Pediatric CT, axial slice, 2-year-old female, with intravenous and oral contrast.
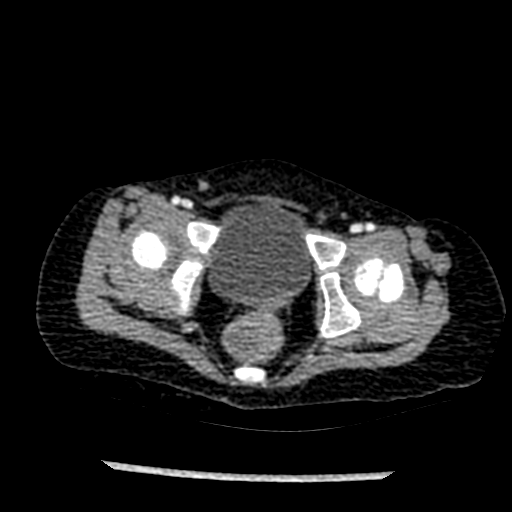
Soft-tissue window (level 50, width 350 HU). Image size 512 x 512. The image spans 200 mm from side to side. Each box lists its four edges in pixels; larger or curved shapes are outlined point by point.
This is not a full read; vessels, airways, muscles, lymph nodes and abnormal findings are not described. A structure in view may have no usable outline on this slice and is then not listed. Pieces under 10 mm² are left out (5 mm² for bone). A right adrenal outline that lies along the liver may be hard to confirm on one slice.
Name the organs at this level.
Right femoral head, urinary bladder, rectum and left femoral head.
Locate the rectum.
Outline (250, 312) (271, 313) (281, 323) (283, 341) (276, 353) (263, 363) (238, 361) (227, 352) (222, 343) (222, 334) (226, 326) (236, 318); 3.9 cm².
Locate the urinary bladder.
Outline (254, 204) (276, 206) (297, 214) (304, 222) (311, 275) (301, 291) (277, 303) (241, 303) (222, 297) (209, 287) (210, 253) (224, 213); 13.2 cm².
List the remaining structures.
Right femoral head: left=133, top=233, right=165, bottom=266; 1.3 cm²
Left femoral head: left=355, top=258, right=403, bottom=300; 2.6 cm²
Other bones: outline (184, 261) (197, 262) (201, 266) (199, 275) (191, 284) (188, 296) (189, 298) (185, 303) (184, 309) (182, 307) (184, 301) (174, 288) (172, 283) (172, 278) (174, 274); left=187, top=222, right=217, bottom=253; left=235, top=367, right=263, bottom=381; left=306, top=234, right=345, bottom=269; outline (333, 272) (335, 272) (339, 277) (339, 287) (346, 300) (359, 313) (360, 322) (356, 327) (348, 331) (327, 337) (322, 334) (321, 330) (326, 310) (326, 298) (324, 290) (320, 284) (320, 279) (325, 274)
Skin surface: outline (254, 158) (296, 164) (405, 212) (454, 224) (471, 236) (485, 253) (505, 302) (497, 338) (480, 374) (463, 387) (403, 401) (331, 403) (287, 409) (233, 409) (216, 399) (181, 393) (138, 373) (110, 368) (94, 374) (85, 373) (65, 365) (50, 352) (36, 319) (38, 278) (56, 229) (78, 200) (106, 186) (194, 172)